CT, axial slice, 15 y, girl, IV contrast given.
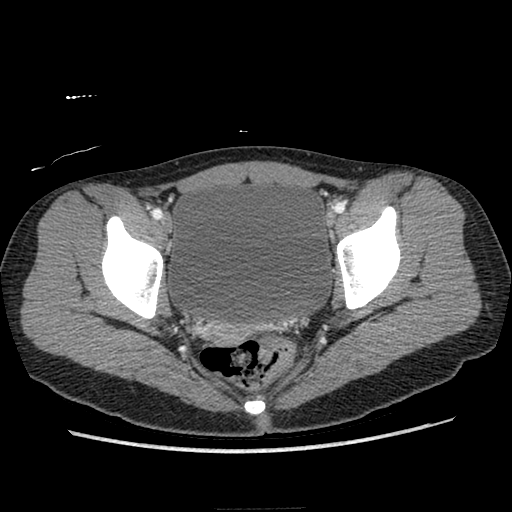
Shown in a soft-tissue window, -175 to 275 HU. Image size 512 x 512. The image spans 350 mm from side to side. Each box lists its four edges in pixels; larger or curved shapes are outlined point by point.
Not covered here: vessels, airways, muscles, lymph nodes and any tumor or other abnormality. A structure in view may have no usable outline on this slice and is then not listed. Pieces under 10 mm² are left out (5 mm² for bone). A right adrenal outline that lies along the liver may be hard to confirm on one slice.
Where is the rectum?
Outline (266, 334) (295, 342) (296, 356) (292, 365) (261, 391) (240, 389) (211, 375) (198, 361) (198, 353) (206, 345) (234, 345) (248, 338).
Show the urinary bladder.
Outline (266, 183) (302, 186) (315, 192) (323, 202) (331, 262) (331, 286) (325, 302) (306, 315) (264, 323) (212, 321) (178, 308) (170, 296) (168, 273) (173, 249) (173, 213) (179, 199) (188, 192) (209, 186).
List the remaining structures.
- Uterus and cervix: left=200, top=323, right=252, bottom=343
- Skeleton: outline (113, 216) (117, 216) (122, 221) (126, 231) (133, 238) (149, 244) (162, 257) (156, 310) (151, 318) (145, 318) (124, 305) (113, 295) (105, 282) (101, 263) (107, 247) (106, 225); left=244, top=400, right=264, bottom=413; outline (388, 206) (396, 213) (395, 234) (400, 250) (398, 268) (379, 294) (366, 304) (351, 309) (345, 302) (337, 245) (347, 235) (373, 224)
- Outer skin contour: outline (232, 146) (284, 146) (350, 160) (400, 164) (439, 174) (463, 186) (485, 212) (510, 263) (510, 295) (491, 349) (467, 362) (449, 381) (356, 421) (305, 433) (270, 435) (254, 441) (198, 441) (151, 433) (67, 401) (37, 381) (20, 354) (1, 296) (1, 254) (25, 213) (45, 195) (77, 180)